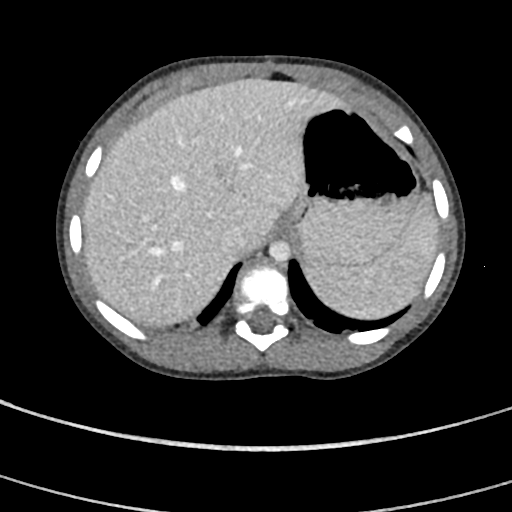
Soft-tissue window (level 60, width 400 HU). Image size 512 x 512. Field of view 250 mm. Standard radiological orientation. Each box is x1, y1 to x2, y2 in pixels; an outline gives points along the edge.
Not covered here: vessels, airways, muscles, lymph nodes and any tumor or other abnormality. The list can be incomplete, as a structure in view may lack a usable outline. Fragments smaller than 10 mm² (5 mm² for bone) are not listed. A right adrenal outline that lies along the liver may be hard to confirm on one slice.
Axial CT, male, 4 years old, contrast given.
On this slice:
Liver at outline [252, 78, 306, 84, 347, 104, 314, 109, 303, 118, 298, 136, 300, 180, 293, 200, 260, 243, 230, 264, 204, 307, 194, 316, 177, 323, 156, 327, 139, 325, 110, 306, 96, 291, 90, 276, 83, 210, 96, 177, 120, 137, 150, 111, 195, 90]. The right lung is at outline [233, 271, 234, 276, 233, 284, 231, 286, 231, 292, 219, 306, 219, 308, 209, 318, 204, 318, 205, 310, 218, 297, 220, 291, 224, 287, 226, 280]. Vertebral canal: x1=250 y1=305 x2=273 y2=331. The left lung is at outline [293, 262, 297, 265, 307, 287, 315, 299, 322, 306, 335, 314, 340, 320, 344, 318, 354, 323, 379, 322, 386, 320, 386, 322, 380, 326, 369, 328, 361, 328, 359, 325, 354, 326, 348, 323, 345, 327, 342, 327, 336, 331, 330, 331, 321, 327, 317, 323, 320, 321, 318, 319, 309, 317, 300, 308, 292, 294, 289, 272, 290, 266]. Stomach at outline [333, 107, 350, 108, 378, 128, 411, 161, 420, 182, 419, 196, 400, 234, 381, 254, 363, 264, 309, 259, 303, 254, 298, 239, 295, 205, 302, 182, 302, 127, 311, 114]. Spleen: outline [424, 192, 433, 204, 437, 235, 427, 275, 416, 295, 402, 307, 378, 317, 351, 316, 322, 299, 310, 277, 312, 265, 315, 262, 348, 267, 370, 264, 401, 236]. The bone is at x1=69 y1=215 x2=81 y2=252; x1=85 y1=147 x2=101 y2=176; outline [98, 301, 102, 302, 116, 313, 125, 318, 141, 332, 144, 337, 136, 338, 129, 336, 114, 326, 104, 317, 98, 309, 96, 303]; outline [242, 320, 247, 324, 250, 331, 254, 334, 270, 334, 278, 325, 284, 327, 287, 330, 287, 333, 283, 337, 271, 343, 265, 349, 260, 350, 251, 342, 236, 332, 236, 324]; x1=238 y1=268 x2=287 y2=315; x1=349 y1=329 x2=388 y2=344; x1=395 y1=126 x2=412 y2=143; outline [440, 254, 442, 254, 444, 257, 443, 271, 435, 289, 427, 297, 425, 294, 425, 285, 436, 258]; x1=433 y1=180 x2=448 y2=218. The body surface (skin) is at outline [213, 55, 305, 56, 333, 60, 363, 70, 389, 86, 411, 107, 441, 150, 463, 210, 465, 245, 461, 268, 446, 303, 431, 324, 380, 365, 336, 380, 266, 377, 194, 381, 168, 377, 142, 367, 116, 349, 87, 321, 72, 299, 57, 254, 56, 211, 64, 176, 79, 143, 102, 113, 145, 75, 172, 62].